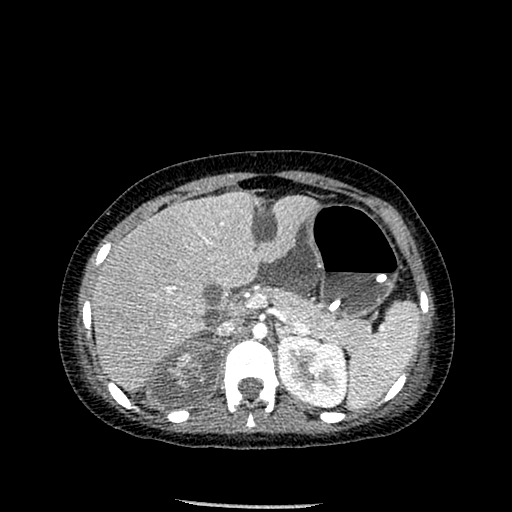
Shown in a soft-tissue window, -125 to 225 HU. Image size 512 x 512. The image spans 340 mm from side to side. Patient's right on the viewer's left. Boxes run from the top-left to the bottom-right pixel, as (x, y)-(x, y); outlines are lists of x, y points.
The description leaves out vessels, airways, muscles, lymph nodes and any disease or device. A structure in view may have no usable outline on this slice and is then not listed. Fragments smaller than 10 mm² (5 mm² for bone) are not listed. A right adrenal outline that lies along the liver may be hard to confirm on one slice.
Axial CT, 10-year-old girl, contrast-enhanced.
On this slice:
- Liver: outline (235, 192) (246, 192) (255, 198) (252, 216) (255, 248) (276, 235) (273, 206) (278, 200) (304, 195) (316, 201) (318, 206) (297, 228) (289, 250) (278, 259) (261, 263) (249, 282) (231, 288) (218, 281) (204, 281) (199, 287) (198, 299) (205, 309) (203, 324) (206, 329) (166, 352) (139, 388) (130, 390) (123, 387) (103, 368) (96, 345) (93, 295) (106, 259) (130, 231) (159, 212) (181, 202); about 96.7 cm² on this slice
- Right kidney: outline (197, 339) (212, 341) (222, 351) (221, 373) (213, 394) (198, 407) (167, 412) (152, 407) (146, 397) (147, 384) (152, 373) (171, 352); about 18.4 cm² on this slice
- Gallbladder: outline (206, 283) (214, 283) (222, 288) (224, 293) (224, 301) (222, 305) (219, 307) (209, 308) (201, 302) (199, 296) (200, 290) (202, 286); about 2.4 cm² on this slice
- Spinal canal: outline (247, 378) (256, 378) (262, 381) (262, 388) (256, 396) (249, 397) (243, 395) (239, 391) (239, 382)
- Pancreas: outline (263, 287) (279, 288) (305, 298) (339, 319) (367, 321) (371, 328) (371, 334) (353, 351) (348, 352) (337, 341) (312, 335) (285, 317) (262, 294) (261, 289); about 12.8 cm² on this slice
- Left adrenal gland: outline (277, 321) (284, 326) (297, 330) (301, 333) (291, 333) (279, 338) (275, 325) (275, 322); about 1.0 cm² on this slice
- Left kidney: outline (288, 336) (304, 336) (321, 343) (330, 342) (341, 349) (346, 367) (346, 389) (340, 403) (333, 407) (319, 407) (303, 401) (287, 389) (280, 377) (278, 346) (281, 340); about 17.8 cm² on this slice
- Stomach: outline (336, 203) (356, 206) (372, 216) (384, 231) (399, 261) (397, 278) (389, 294) (370, 313) (358, 317) (330, 313) (320, 301) (321, 265) (310, 236) (310, 227) (318, 209); about 33.9 cm² on this slice
- Spleen: outline (399, 301) (412, 302) (419, 314) (417, 338) (411, 356) (400, 375) (377, 400) (362, 409) (351, 410) (347, 407) (350, 358) (377, 332) (389, 307); about 20.5 cm² on this slice
- Skeleton: (82, 302)-(91, 327); (96, 244)-(109, 264); outline (111, 383) (114, 384) (123, 393) (131, 406) (126, 407) (119, 403) (113, 397) (109, 390) (109, 384); (168, 411)-(188, 422); outline (249, 340) (264, 346) (273, 358) (273, 368) (277, 385) (273, 395) (273, 408) (270, 411) (266, 411) (269, 403) (259, 396) (264, 386) (263, 380) (253, 376) (244, 377) (237, 383) (241, 399) (233, 406) (233, 411) (228, 408) (224, 386) (227, 356) (238, 344); (247, 416)-(254, 426); (321, 412)-(343, 422); (385, 376)-(405, 399); (420, 292)-(428, 311)
- Outer skin contour: outline (248, 150) (310, 150) (366, 164) (401, 189) (434, 239) (445, 263) (453, 294) (453, 354) (435, 399) (419, 418) (403, 429) (382, 437) (315, 447) (183, 447) (137, 437) (108, 425) (95, 416) (73, 390) (58, 345) (58, 306) (68, 263) (82, 236) (112, 202) (145, 176) (186, 160)